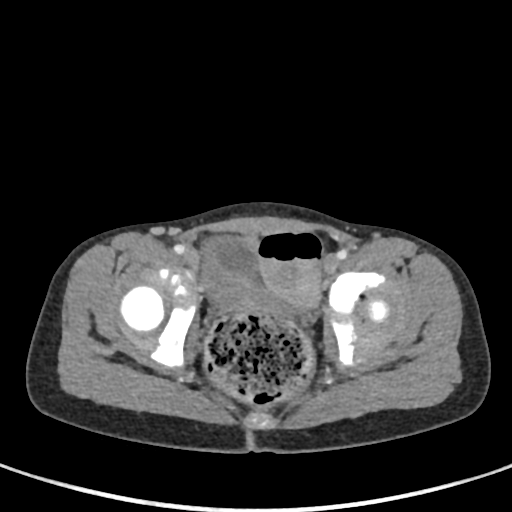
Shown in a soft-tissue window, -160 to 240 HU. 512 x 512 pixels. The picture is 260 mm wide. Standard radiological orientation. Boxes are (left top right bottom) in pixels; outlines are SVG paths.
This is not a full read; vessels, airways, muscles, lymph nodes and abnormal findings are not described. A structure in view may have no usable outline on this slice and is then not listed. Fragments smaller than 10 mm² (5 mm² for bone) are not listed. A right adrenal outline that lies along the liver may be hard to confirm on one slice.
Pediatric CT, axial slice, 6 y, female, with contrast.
Outlined structures:
- Small intestine: outline M281 231L312 232L323 244L321 296L314 309L295 307L267 291L244 287L220 271L210 255V244L219 236L240 235L254 247L261 236Z
- Urinary bladder: outline M206 263L211 264L219 273L241 287L243 291L218 292L208 289L204 285L203 280V269Z
- Rectum: outline M246 312L282 317L306 335L316 363L313 379L302 393L282 403L255 407L234 399L208 381L203 359L208 331L218 319Z
- Uterus and cervix: (223 298 269 311)
- Right femoral head: (121 286 163 330)
- Left femoral head: (370 300 386 321)
- Other bones: outline M190 307L194 309V312L184 337L181 363L178 365H166L157 361L153 357V354L159 345V338L166 327L173 310L176 308L185 310Z; (176 286 184 293); outline M348 272H372L381 276L383 279L377 285L365 288L358 295L351 310L347 313H342L334 309L331 305L330 291L332 285L338 277Z; (333 323 353 363)
- Skin surface: outline M243 202L292 204L351 222L393 228L421 238L449 255L471 284L487 340L490 378L480 405L459 421L417 435L363 447L298 455H222L155 447L86 431L41 412L28 394L26 360L46 291L68 254L85 240L108 230L182 218Z